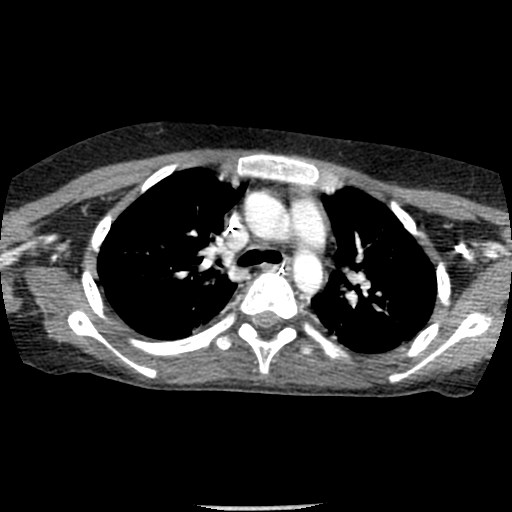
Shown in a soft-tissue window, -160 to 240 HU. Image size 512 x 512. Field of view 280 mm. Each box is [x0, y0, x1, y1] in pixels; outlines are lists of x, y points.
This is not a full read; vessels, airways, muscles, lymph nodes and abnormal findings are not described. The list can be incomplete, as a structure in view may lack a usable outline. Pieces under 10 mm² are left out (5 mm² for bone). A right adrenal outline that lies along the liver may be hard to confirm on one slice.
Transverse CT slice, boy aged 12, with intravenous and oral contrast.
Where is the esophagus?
At [276, 265, 286, 275].
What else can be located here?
Right lung: outline 191,168 207,170 218,181 235,190 243,190 239,199 223,214 221,230 218,233 211,231 207,244 196,252 200,261 194,265 198,273 208,270 216,273 203,282 205,286 225,276 235,288 222,308 209,320 195,325 188,335 159,339 137,331 116,312 98,274 98,256 112,225 129,206 168,176 with a hole 194,226 198,235 195,238 187,236 185,232 with a hole 179,269 187,269 190,274 183,280 172,278 171,272; 48.2 cm²
Spinal canal: [257, 310, 276, 328]
Left lung: outline 346,187 360,190 384,204 415,240 435,272 435,300 429,318 412,337 386,351 364,353 347,347 321,322 312,307 312,299 324,289 337,268 334,260 338,247 336,237 322,197 with a hole 355,233 365,248 364,258 359,263 355,261 with a hole 346,265 356,271 363,270 371,282 368,296 361,296 354,308 340,290 342,285 350,286 340,269; 39.2 cm²
Bones: outline 75,311 81,311 87,316 97,332 112,349 93,336 77,334 70,327 68,323 68,318; outline 86,272 88,272 91,276 99,293 102,306 102,317 92,309 86,296 82,282 83,275; [92, 217, 111, 250]; outline 114,350 129,361 139,366 154,370 155,375 153,377 150,377 137,370 116,354; outline 230,315 233,316 233,321 228,327 216,334 207,345 194,350 180,352 177,354 162,355 149,352 134,343 135,341 163,343 174,342 189,338 211,328; [142, 166, 174, 190]; [217, 338, 229, 349]; [238, 155, 318, 184]; outline 245,323 255,330 255,337 257,340 268,344 275,341 277,339 278,334 286,328 291,328 295,331 295,336 290,341 280,347 271,357 267,366 266,373 260,370 260,363 253,348 239,334 239,329; [241, 273, 297, 318]; outline 306,325 308,325 317,332 334,347 336,350 336,354 333,357 326,352 325,348 319,341 307,332 305,329; outline 472,313 478,313 480,315 490,318 489,325 483,332 480,334 466,336 459,339 424,365 409,373 405,377 402,377 394,381 390,379 390,377 395,374 404,374 411,370 441,347 455,333 455,331 461,323; [391, 202, 417, 233]; outline 433,324 437,324 437,333 420,352 414,356 410,355 409,351 416,338 425,329; [436, 265, 449, 304]
Skin surface: outline 170,120 274,128 391,144 454,158 493,173 510,211 510,300 491,355 474,387 460,396 418,393 395,397 170,391 147,389 86,373 49,373 30,365 18,349 1,301 1,211 13,181 34,163 91,136 131,124